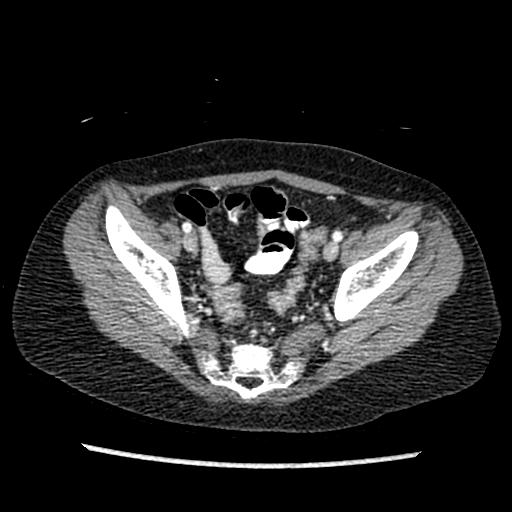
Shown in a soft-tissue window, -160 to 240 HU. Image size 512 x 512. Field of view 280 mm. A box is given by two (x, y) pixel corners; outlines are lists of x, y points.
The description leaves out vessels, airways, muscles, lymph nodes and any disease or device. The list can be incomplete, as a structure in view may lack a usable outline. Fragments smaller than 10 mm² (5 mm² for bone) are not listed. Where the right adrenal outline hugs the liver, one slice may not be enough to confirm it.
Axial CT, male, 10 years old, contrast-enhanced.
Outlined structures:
The small intestine is at outline (258, 184) (282, 191) (288, 205) (293, 204) (307, 212) (310, 223) (296, 231) (295, 245) (280, 271) (255, 274) (247, 271) (244, 264) (257, 246) (256, 213) (252, 206) (248, 206) (239, 214) (236, 225) (228, 220) (222, 204) (208, 214) (207, 226) (222, 259) (232, 261) (234, 269) (225, 281) (210, 283) (202, 269) (199, 233) (174, 211) (172, 199) (179, 192) (201, 187) (212, 190) (222, 200) (231, 192) (246, 191). Large intestine: (209, 283)-(241, 299); outline (321, 225) (327, 228) (328, 236) (326, 241) (319, 246) (317, 256) (313, 263) (305, 269) (305, 286) (303, 290) (295, 302) (285, 312) (277, 313) (273, 311) (266, 303) (266, 295) (269, 292) (278, 290) (295, 267) (298, 261) (301, 232) (304, 229) (310, 229). The rectum is at (214, 300)-(245, 324). Bones at outline (111, 206) (120, 212) (131, 229) (146, 245) (173, 266) (183, 311) (180, 319) (167, 315) (115, 254) (106, 230) (106, 214); outline (244, 345) (257, 346) (265, 348) (268, 351) (269, 359) (264, 371) (270, 383) (279, 382) (282, 384) (284, 382) (283, 370) (290, 362) (293, 362) (293, 366) (297, 366) (294, 369) (295, 379) (285, 387) (272, 388) (248, 398) (242, 397) (236, 390) (227, 386) (214, 386) (205, 375) (207, 367) (204, 362) (214, 359) (220, 368) (220, 377) (224, 381) (230, 381) (233, 377) (231, 374) (231, 366) (235, 361) (232, 354) (237, 351) (234, 348) with a hole (254, 367) (261, 372) (259, 375) (264, 380) (260, 386) (248, 390) (234, 381) (237, 375) (246, 375) (246, 373); outline (407, 231) (415, 232) (418, 240) (403, 271) (387, 288) (362, 308) (358, 315) (343, 321) (337, 319) (334, 304) (342, 274) (350, 266) (372, 256). The skin surface is at outline (227, 138) (306, 142) (343, 148) (419, 176) (440, 188) (459, 209) (477, 239) (499, 311) (495, 344) (475, 382) (453, 395) (356, 427) (307, 434) (251, 433) (181, 425) (138, 415) (81, 393) (30, 364) (14, 336) (13, 298) (28, 247) (57, 200) (85, 175) (105, 164).